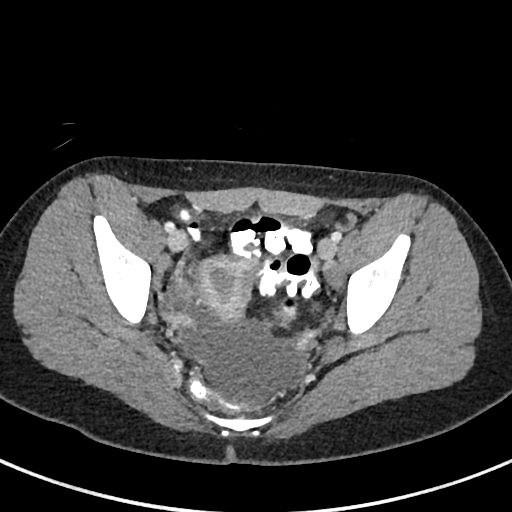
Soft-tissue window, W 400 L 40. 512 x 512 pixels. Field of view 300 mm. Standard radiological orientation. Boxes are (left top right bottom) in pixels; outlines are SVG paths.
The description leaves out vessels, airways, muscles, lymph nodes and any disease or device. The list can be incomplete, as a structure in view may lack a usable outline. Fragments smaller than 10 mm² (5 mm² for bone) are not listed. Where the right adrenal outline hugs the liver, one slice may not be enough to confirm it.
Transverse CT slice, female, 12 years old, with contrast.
Anatomy:
| Organ or tissue | Where |
|---|---|
| Small intestine | outline M177 203L187 206L199 220L201 226L199 242L193 241L187 230L172 215L170 207Z |
| Large intestine | outline M250 213L276 216L313 233L311 241L319 265L320 288L298 306L295 324L289 329L279 324L280 312L276 301L258 293L249 261L229 250L228 224Z |
| Rectum | outline M193 365L200 367L206 382L219 395L229 402L239 405H258L261 408L258 411L246 415H225L199 406L190 398L186 391L187 373L189 368Z |
| Uterus and cervix | outline M217 254L242 259L248 265L250 271L251 289L249 297L243 309L234 316H225L213 309L206 300L200 286L197 271L199 263Z |
| Gonad (ovary) | (157 273 209 341) |
| Bones | outline M98 215L106 219L116 239L149 266L148 298L144 314L137 322H131L125 318L118 311L107 292L93 227L94 218Z; outline M207 415L225 420H258L267 417H269L270 419L269 421L258 426L250 427L244 430H236L224 425H220L213 420L209 419Z; outline M400 234L408 236L410 244L394 295L385 311L370 327L360 333H354L347 321L349 279L354 272L380 258Z |
| Skin surface | outline M100 156L309 164L406 174L436 185L476 222L510 271V397L451 431L417 443L350 459L282 467L202 465L133 453L104 445L1 402V226L50 178L77 162Z |